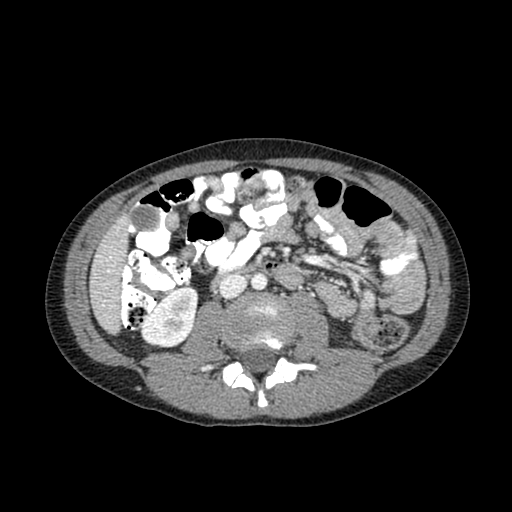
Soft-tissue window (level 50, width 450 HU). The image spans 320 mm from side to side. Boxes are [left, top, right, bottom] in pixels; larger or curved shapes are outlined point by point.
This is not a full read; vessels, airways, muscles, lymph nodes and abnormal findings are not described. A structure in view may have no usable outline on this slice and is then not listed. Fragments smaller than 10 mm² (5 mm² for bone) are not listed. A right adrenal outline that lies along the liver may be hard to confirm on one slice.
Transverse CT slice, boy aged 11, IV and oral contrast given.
Anatomy:
- Liver: outline 124,213 127,214 129,223 126,259 120,276 119,330 117,333 111,334 102,327 92,308 90,276 94,258 102,239 114,222; 12.1 cm²
- Large intestine: outline 130,234 134,236 135,246 142,250 146,257 160,259 170,255 177,256 187,261 191,269 188,283 177,285 164,292 136,331 128,331 124,328 121,313 122,272 128,258; [236, 188, 255, 205]; [286, 174, 305, 192]; [352, 315, 410, 352]; 22.8 cm²
- Small intestine: outline 245,167 280,172 284,179 283,190 288,195 320,174 354,182 378,194 397,212 396,219 413,232 419,243 426,273 426,294 422,306 412,314 379,310 377,295 381,288 381,274 375,254 376,241 370,240 354,260 340,257 323,241 306,235 307,210 303,205 299,205 292,215 293,231 301,243 267,241 255,249 244,265 222,271 205,274 194,271 191,263 181,256 185,236 178,231 169,235 167,250 157,256 136,245 137,235 129,231 129,226 131,224 146,234 156,234 163,218 158,206 150,203 137,205 139,198 178,178 222,175; [274, 262, 304, 290]; [314, 281, 356, 320]; 89.3 cm²
- Gallbladder: [131, 205, 161, 233]; 2.8 cm²
- Right kidney: [142, 287, 196, 346]; 8.9 cm²
- Duodenum: outline 270,260 276,260 279,263 279,268 272,273 247,271 231,273 221,279 215,291 210,292 208,290 215,276 219,273 228,272 237,268 253,264 268,262; 2.4 cm²
- Bones: [223, 362, 254, 390]; [258, 390, 267, 407]; outline 281,358 293,364 312,364 315,366 315,368 299,369 296,373 295,378 291,381 277,383 270,388 267,388 265,385 266,378 272,374 276,364
- Skin surface: outline 236,138 302,140 373,160 410,180 443,213 465,259 469,307 463,331 454,348 424,381 367,411 321,425 197,425 139,407 105,391 82,376 63,356 48,327 45,294 54,252 71,221 96,195 126,174 184,150